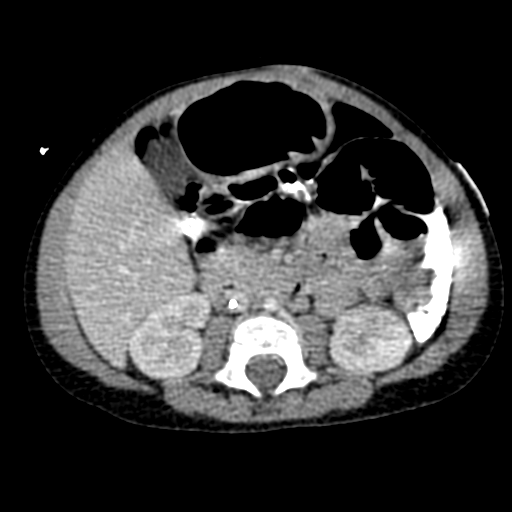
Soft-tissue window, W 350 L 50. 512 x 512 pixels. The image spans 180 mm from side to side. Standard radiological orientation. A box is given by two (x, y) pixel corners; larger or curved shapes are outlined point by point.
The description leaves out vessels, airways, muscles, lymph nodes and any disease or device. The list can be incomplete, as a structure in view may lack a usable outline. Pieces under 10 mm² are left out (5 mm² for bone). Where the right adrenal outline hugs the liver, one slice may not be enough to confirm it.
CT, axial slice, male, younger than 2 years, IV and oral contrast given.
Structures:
| Structure | Location |
|---|---|
| Liver | outline (127, 134) (134, 135) (132, 153) (135, 159) (179, 218) (194, 284) (190, 289) (164, 299) (137, 321) (127, 337) (126, 361) (121, 369) (94, 348) (78, 320) (68, 288) (65, 248) (72, 210) (85, 179) (101, 156) |
| Right kidney | outline (185, 293) (201, 294) (210, 302) (209, 315) (204, 325) (198, 329) (202, 343) (201, 355) (194, 369) (186, 375) (166, 379) (152, 377) (142, 371) (132, 359) (129, 350) (130, 338) (149, 314) |
| Large bowel | outline (161, 120) (170, 121) (172, 127) (171, 133) (168, 136) (158, 137) (151, 141) (147, 145) (144, 159) (138, 159) (135, 154) (134, 145) (135, 138) (139, 129) (146, 124); outline (334, 99) (353, 104) (378, 117) (391, 128) (395, 137) (363, 136) (344, 144) (316, 174) (311, 202) (281, 193) (245, 203) (225, 192) (214, 191) (201, 201) (198, 209) (200, 216) (209, 223) (209, 228) (192, 237) (186, 232) (176, 203) (189, 180) (203, 184) (244, 180) (319, 155) (332, 137) (334, 122) (330, 105); outline (437, 198) (445, 212) (450, 234) (451, 275) (449, 292) (446, 307) (438, 325) (426, 339) (418, 341) (414, 336) (408, 314) (417, 312) (431, 299) (430, 282) (434, 278) (434, 274) (430, 270) (422, 268) (420, 263) (429, 234) (425, 217) (434, 209) |
| Gallbladder | (147, 140)-(186, 192) |
| Stomach | outline (246, 77) (282, 78) (318, 97) (326, 105) (330, 118) (328, 138) (319, 152) (308, 157) (234, 179) (207, 177) (195, 169) (182, 152) (176, 137) (176, 116) (192, 100) (231, 80) |
| Duodenum | (192, 234)-(242, 305); (280, 268)-(312, 298) |
| Small bowel | outline (366, 138) (404, 142) (423, 160) (433, 179) (435, 197) (431, 210) (423, 216) (426, 239) (418, 264) (421, 270) (432, 275) (427, 283) (429, 299) (417, 309) (407, 312) (383, 303) (365, 301) (350, 305) (330, 318) (323, 317) (316, 313) (312, 299) (312, 274) (294, 265) (290, 252) (279, 248) (257, 251) (241, 243) (224, 241) (210, 231) (212, 224) (201, 214) (200, 207) (204, 199) (214, 193) (225, 194) (245, 205) (281, 195) (312, 205) (316, 200) (316, 179) (320, 172) (348, 144) |
| Pancreas | outline (232, 245) (244, 247) (260, 256) (275, 262) (279, 266) (280, 270) (278, 277) (266, 284) (255, 285) (249, 283) (234, 265) (228, 254) (227, 248) |
| Left kidney | outline (359, 305) (386, 308) (407, 326) (411, 344) (398, 365) (379, 371) (354, 371) (341, 367) (332, 359) (329, 344) (335, 320) (342, 312) |
| Bone | outline (260, 316) (283, 322) (295, 331) (303, 365) (315, 374) (314, 378) (302, 386) (289, 387) (276, 393) (288, 369) (285, 360) (277, 353) (254, 354) (244, 366) (245, 376) (256, 388) (258, 395) (246, 389) (230, 386) (216, 378) (216, 374) (226, 366) (229, 360) (237, 327) (249, 319) |
| Body surface (skin) | outline (268, 64) (318, 68) (372, 90) (417, 123) (461, 167) (487, 210) (503, 270) (503, 316) (489, 357) (463, 388) (441, 401) (376, 419) (321, 427) (257, 433) (161, 429) (129, 423) (73, 397) (52, 379) (38, 358) (24, 315) (22, 286) (26, 255) (46, 201) (77, 154) (111, 120) (135, 102) (177, 82) |